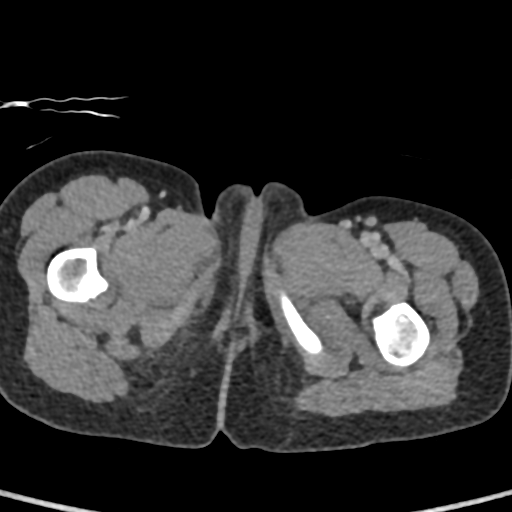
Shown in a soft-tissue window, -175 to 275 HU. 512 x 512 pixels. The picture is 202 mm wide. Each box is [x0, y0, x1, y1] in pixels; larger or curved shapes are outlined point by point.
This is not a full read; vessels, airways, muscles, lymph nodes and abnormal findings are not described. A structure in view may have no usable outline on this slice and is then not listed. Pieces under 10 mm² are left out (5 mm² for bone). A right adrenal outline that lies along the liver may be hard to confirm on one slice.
Axial CT, 7-year-old female, with contrast.
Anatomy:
| Organ or tissue | Where |
|---|---|
| Upper right femur | outline 84,248 94,250 97,272 106,282 106,287 97,295 83,301 66,300 55,296 50,290 47,280 47,271 51,261 62,252 |
| Upper left femur | outline 399,303 409,305 420,317 428,332 428,343 424,351 414,361 405,365 392,363 383,355 378,345 373,325 375,318 |
| Remaining bones | outline 283,298 286,298 291,303 303,322 317,337 320,343 320,349 317,352 312,353 308,351 300,344 296,338 284,314 282,307 |
| Body surface (skin) | outline 84,150 135,154 182,170 197,183 207,214 213,211 218,196 227,188 279,184 295,192 305,209 313,215 360,198 391,196 428,204 466,220 485,237 510,274 510,279 507,279 511,295 511,388 507,397 510,401 482,423 452,435 319,453 252,451 234,445 223,433 200,447 160,447 70,433 21,413 1,401 0,395 1,196 41,165 |